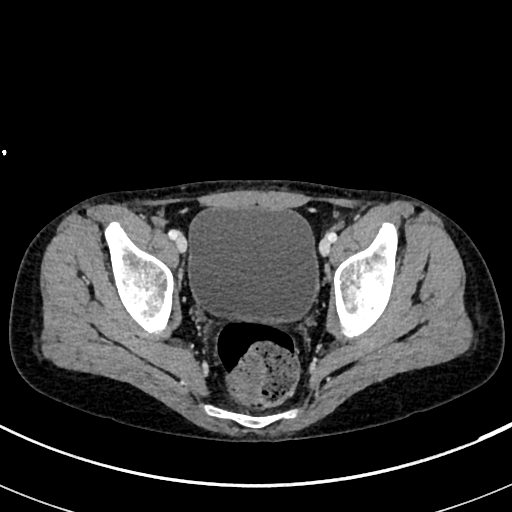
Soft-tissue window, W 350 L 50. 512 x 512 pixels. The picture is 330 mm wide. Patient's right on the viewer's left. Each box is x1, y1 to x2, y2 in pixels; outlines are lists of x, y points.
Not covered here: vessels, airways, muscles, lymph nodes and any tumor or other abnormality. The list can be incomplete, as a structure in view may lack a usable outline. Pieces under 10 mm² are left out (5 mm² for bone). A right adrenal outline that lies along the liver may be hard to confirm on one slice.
Pediatric CT, axial slice, 5-year-old male, with contrast.
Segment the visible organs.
Urinary bladder at outline [252, 206, 293, 210, 311, 228, 318, 267, 317, 292, 308, 311, 292, 321, 218, 316, 205, 310, 192, 294, 188, 258, 189, 228, 194, 217, 207, 208]. Rectum at outline [232, 320, 264, 322, 292, 335, 300, 364, 299, 376, 295, 388, 281, 404, 252, 409, 239, 404, 229, 394, 215, 342, 222, 324]. The skeleton is at outline [112, 222, 119, 224, 136, 247, 159, 260, 171, 272, 173, 279, 171, 309, 165, 326, 160, 330, 152, 332, 146, 330, 131, 316, 120, 298, 105, 234]; outline [206, 406, 211, 406, 213, 408, 223, 410, 226, 412, 242, 414, 252, 417, 272, 416, 292, 411, 295, 415, 293, 417, 282, 416, 260, 427, 251, 427, 229, 417, 219, 417, 216, 415, 211, 415, 206, 410]; outline [385, 222, 393, 225, 397, 237, 390, 294, 377, 319, 364, 331, 350, 337, 344, 333, 345, 328, 336, 309, 334, 275, 344, 261, 371, 244]. Outer skin contour at outline [208, 180, 296, 180, 358, 190, 382, 190, 410, 196, 435, 208, 469, 237, 493, 280, 504, 327, 504, 348, 496, 370, 482, 385, 465, 395, 386, 425, 310, 441, 254, 445, 180, 439, 129, 427, 59, 403, 32, 388, 14, 365, 8, 328, 18, 268, 35, 236, 72, 206, 99, 194].